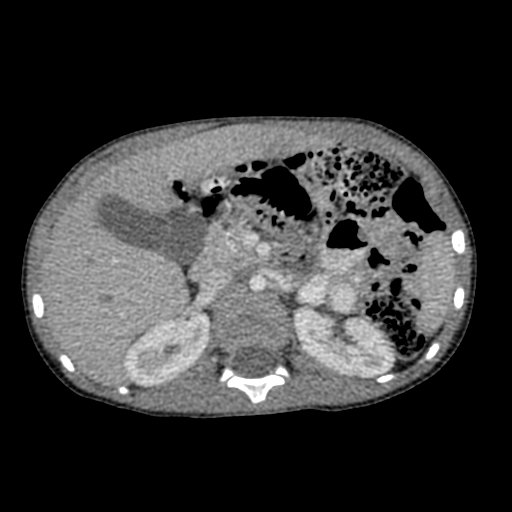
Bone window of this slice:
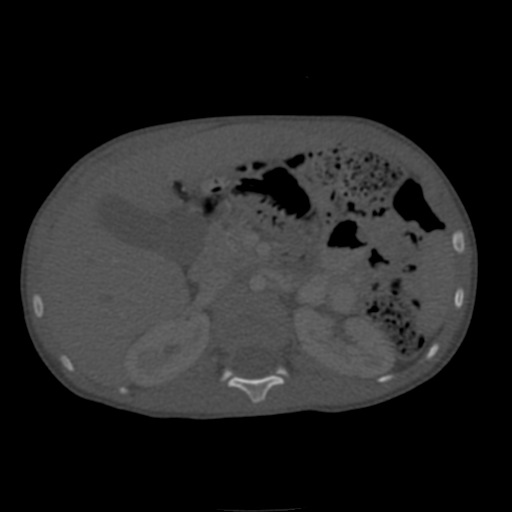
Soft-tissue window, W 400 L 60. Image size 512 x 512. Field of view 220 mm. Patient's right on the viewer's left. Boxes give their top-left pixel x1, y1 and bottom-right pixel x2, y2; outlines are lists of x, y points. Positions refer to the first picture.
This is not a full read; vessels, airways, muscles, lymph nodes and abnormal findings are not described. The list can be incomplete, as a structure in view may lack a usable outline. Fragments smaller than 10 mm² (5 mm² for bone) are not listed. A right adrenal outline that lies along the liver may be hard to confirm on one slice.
CT, axial slice, 2 y, male, IV and oral contrast given.
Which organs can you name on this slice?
Liver, gallbladder, right kidney, large intestine, duodenum, pancreas, left kidney, small intestine and spleen.
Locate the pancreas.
Outline [242, 210, 246, 210, 249, 215, 240, 233, 239, 242, 248, 253, 250, 258, 244, 268, 239, 271, 233, 271, 226, 267, 218, 258, 214, 251, 214, 246, 221, 232, 239, 216, 239, 213].
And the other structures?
Liver: outline [252, 124, 293, 128, 324, 136, 334, 143, 245, 157, 192, 179, 173, 177, 169, 186, 180, 202, 166, 210, 145, 207, 117, 189, 101, 191, 95, 197, 94, 214, 101, 228, 128, 246, 174, 262, 185, 278, 188, 299, 177, 314, 154, 320, 128, 344, 122, 357, 130, 378, 128, 383, 112, 383, 89, 374, 57, 341, 42, 296, 42, 257, 48, 234, 56, 220, 88, 183, 121, 160, 203, 132]
Gallbladder: outline [108, 191, 117, 192, 141, 208, 157, 214, 181, 207, 199, 212, 207, 223, 200, 251, 191, 260, 181, 262, 114, 236, 102, 226, 96, 212, 98, 197]
Right kidney: outline [190, 311, 200, 311, 208, 320, 207, 342, 199, 357, 182, 372, 165, 382, 142, 385, 134, 381, 125, 363, 130, 344, 155, 324]
Large intestine: outline [336, 146, 370, 150, 411, 171, 429, 206, 446, 225, 443, 229, 432, 230, 421, 245, 419, 326, 427, 334, 427, 341, 424, 351, 414, 359, 401, 359, 385, 327, 377, 319, 355, 311, 372, 250, 372, 238, 355, 217, 350, 214, 336, 217, 319, 238, 312, 266, 301, 275, 284, 275, 276, 265, 270, 243, 255, 224, 246, 203, 229, 199, 216, 214, 208, 216, 183, 201, 172, 187, 175, 180, 191, 182, 244, 160]
Duodenum: outline [235, 201, 240, 205, 237, 213, 219, 230, 210, 246, 212, 256, 229, 273, 231, 277, 230, 281, 209, 305, 191, 309, 189, 307, 197, 295, 198, 285, 188, 277, 186, 273, 187, 270, 198, 260, 206, 246, 209, 236, 209, 225, 223, 213, 230, 203]
Left kidney: outline [301, 306, 308, 306, 339, 320, 360, 316, 370, 319, 384, 332, 391, 344, 394, 352, 392, 366, 374, 377, 353, 377, 314, 358, 303, 348, 296, 334, 293, 312]
Small intestine: outline [343, 217, 353, 219, 369, 238, 369, 251, 352, 311, 340, 314, 321, 305, 297, 303, 296, 292, 318, 268, 326, 232]
Spleen: outline [435, 231, 442, 232, 449, 242, 453, 260, 453, 281, 449, 302, 440, 326, 435, 331, 428, 331, 422, 326, 421, 321, 424, 305, 422, 285, 424, 249, 427, 238]
Bones: x1=33 y1=294 x2=43 y2=317; x1=60 y1=355 x2=73 y2=371; outline [279, 367, 283, 368, 287, 372, 287, 376, 282, 376, 284, 382, 282, 384, 272, 386, 266, 392, 264, 399, 257, 402, 252, 401, 243, 390, 237, 387, 229, 386, 227, 384, 228, 381, 226, 379, 223, 381, 221, 379, 225, 370, 227, 369, 235, 372, 239, 377, 247, 379, 256, 379, 274, 374]; x1=379 y1=375 x2=390 y2=381; x1=426 y1=344 x2=438 y2=358; x1=452 y1=230 x2=464 y2=252; x1=454 y1=288 x2=463 y2=308
Skin surface: outline [262, 115, 345, 116, 370, 120, 408, 139, 444, 175, 465, 211, 476, 252, 471, 315, 453, 354, 430, 377, 398, 395, 362, 407, 333, 411, 304, 410, 214, 418, 164, 417, 101, 403, 67, 387, 44, 362, 32, 340, 21, 294, 26, 240, 49, 194, 84, 156, 124, 134, 193, 119]